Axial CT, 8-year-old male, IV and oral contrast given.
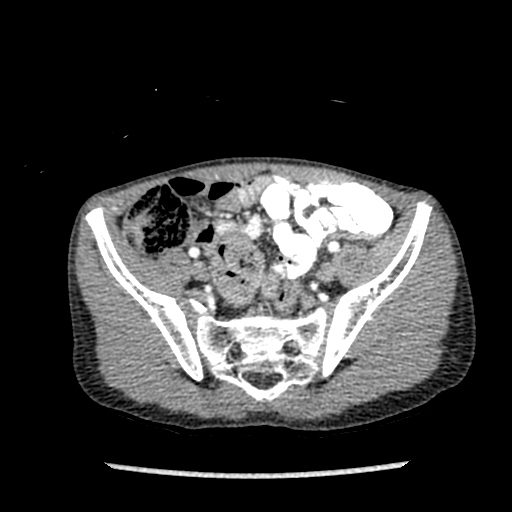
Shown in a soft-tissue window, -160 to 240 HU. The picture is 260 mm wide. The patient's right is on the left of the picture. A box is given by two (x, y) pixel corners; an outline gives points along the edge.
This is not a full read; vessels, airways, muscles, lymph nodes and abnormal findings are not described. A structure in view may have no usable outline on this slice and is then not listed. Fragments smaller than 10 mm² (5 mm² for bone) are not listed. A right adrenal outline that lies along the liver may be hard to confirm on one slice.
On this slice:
Small intestine at outline (265, 170) (309, 183) (355, 183) (371, 188) (392, 207) (389, 227) (381, 233) (335, 231) (323, 240) (300, 277) (278, 277) (272, 273) (271, 264) (279, 248) (267, 231) (263, 230) (255, 237) (232, 230) (220, 232) (216, 221) (216, 210) (224, 198) (239, 190) (252, 175); 26.7 cm². Large intestine: outline (176, 175) (239, 181) (239, 186) (226, 194) (214, 209) (212, 218) (216, 231) (226, 236) (237, 234) (250, 241) (259, 252) (263, 269) (274, 280) (298, 283) (298, 302) (293, 307) (287, 310) (277, 307) (266, 299) (261, 290) (247, 306) (229, 301) (214, 287) (208, 262) (197, 243) (162, 260) (145, 259) (129, 249) (123, 231) (129, 207) (150, 187); (347, 234)-(374, 241); 28.3 cm². Bones: outline (96, 208) (102, 209) (111, 242) (127, 270) (144, 287) (172, 297) (183, 312) (199, 356) (201, 379) (194, 379) (182, 367) (160, 329) (151, 321) (152, 318) (148, 312) (109, 270) (86, 219) (87, 214); (190, 299)-(206, 313); outline (419, 202) (431, 209) (415, 261) (398, 286) (370, 314) (371, 319) (364, 323) (330, 373) (325, 376) (322, 371) (326, 349) (324, 339) (313, 358) (317, 364) (313, 376) (303, 384) (290, 384) (271, 399) (256, 399) (239, 385) (217, 377) (198, 345) (196, 332) (200, 316) (210, 316) (217, 322) (246, 317) (296, 320) (321, 308) (326, 315) (325, 339) (340, 298) (378, 276) (397, 254) with a hole (291, 338) (299, 343) (302, 354) (277, 354) (283, 342) with a hole (234, 341) (242, 344) (247, 357) (229, 365) (224, 361) (224, 350) with a hole (242, 371) (278, 371) (283, 380) (269, 390) (258, 390) (241, 378). The skin surface is at outline (259, 155) (307, 158) (352, 168) (424, 190) (441, 204) (461, 245) (475, 314) (474, 354) (467, 372) (458, 383) (409, 411) (372, 423) (329, 431) (275, 427) (181, 428) (105, 407) (83, 390) (73, 367) (66, 278) (70, 231) (80, 207) (92, 195) (118, 184) (168, 174) (207, 160).